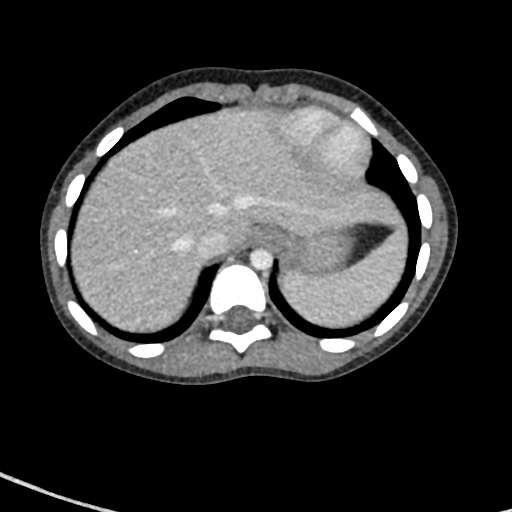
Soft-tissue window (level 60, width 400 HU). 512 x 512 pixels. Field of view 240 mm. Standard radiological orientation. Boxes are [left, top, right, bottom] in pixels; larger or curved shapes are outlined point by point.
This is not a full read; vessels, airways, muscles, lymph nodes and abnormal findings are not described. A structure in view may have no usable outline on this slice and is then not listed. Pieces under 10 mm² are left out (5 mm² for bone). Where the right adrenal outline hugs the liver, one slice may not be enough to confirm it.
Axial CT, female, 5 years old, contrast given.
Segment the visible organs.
- Spinal canal: [224, 305, 254, 333]
- Right lung: outline 181,98 194,98 197,100 202,100 204,102 213,103 216,107 210,111 194,113 192,115 188,115 186,117 182,117 180,119 176,119 174,121 170,121 168,123 154,127 128,141 117,150 112,150 127,132 165,106; outline 212,267 214,268 214,273 209,282 209,288 205,300 191,320 191,322 182,331 168,339 164,339 161,341 136,340 128,338 119,333 134,336 151,336 153,334 160,334 165,330 178,324 187,314 194,303 198,291 202,286 202,280 205,272
- Left lung: outline 272,283 274,284 275,289 279,293 283,301 296,316 309,325 326,331 326,333 322,335 310,333 300,328 295,323 293,323 275,303 271,294; outline 375,141 397,163 397,167 415,199 419,217 419,248 415,258 413,274 397,304 378,321 363,327 390,301 400,287 410,255 410,227 403,211 389,191 373,183 368,177 374,159
- Heart: outline 310,103 354,122 367,134 370,143 369,160 359,177 339,180 330,176 313,149 286,143 278,136 277,125 280,118 289,110
- Esophagus: [253, 223, 283, 245]
- Liver: outline 243,105 279,108 281,113 275,123 275,133 281,143 313,152 319,167 334,181 363,183 380,190 391,201 402,222 363,221 302,237 279,225 262,221 245,242 202,262 187,300 168,324 150,331 131,331 113,324 85,298 72,262 74,231 93,182 116,155 141,138 188,118
- Spleen: outline 401,227 406,229 407,234 401,276 384,302 359,322 344,327 314,323 299,314 284,296 280,288 280,276 284,271 300,269 325,274 345,270
- Stomach: [285, 228, 355, 271]
- Bones: [54, 229, 66, 265]; [65, 174, 84, 206]; [68, 301, 96, 334]; [96, 127, 122, 155]; [130, 344, 163, 357]; [210, 266, 265, 314]; outline 258,325 264,326 269,331 269,336 253,341 241,352 238,351 229,342 212,339 210,337 210,334 213,330 221,330 240,335 251,331 254,327; [320, 339, 354, 352]; [351, 108, 377, 134]; [374, 302, 407, 336]; [398, 154, 417, 182]; [416, 243, 429, 279]; [417, 194, 432, 227]
- Skin surface: outline 201,67 298,68 345,80 383,105 416,139 441,172 451,192 457,216 453,258 441,287 420,321 382,355 353,371 318,381 252,376 207,384 169,383 134,375 98,359 77,343 60,322 48,296 40,256 42,214 56,176 78,144 124,100 165,76